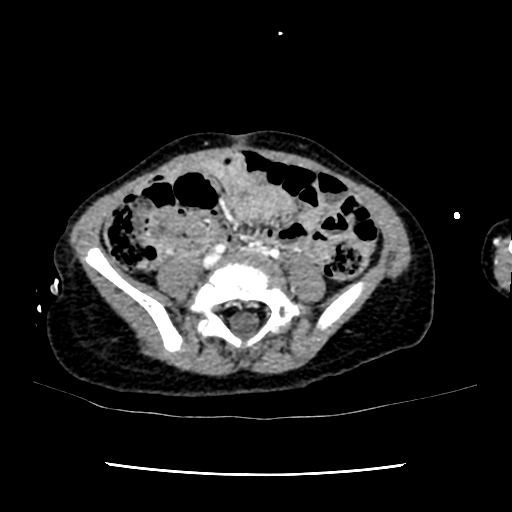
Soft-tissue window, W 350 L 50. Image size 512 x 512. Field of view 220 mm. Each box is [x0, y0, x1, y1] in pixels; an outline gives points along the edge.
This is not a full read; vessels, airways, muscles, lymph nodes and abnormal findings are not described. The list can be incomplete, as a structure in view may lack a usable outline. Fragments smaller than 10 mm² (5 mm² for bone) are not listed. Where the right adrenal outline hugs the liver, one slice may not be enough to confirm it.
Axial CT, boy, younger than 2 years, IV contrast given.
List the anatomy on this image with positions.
[{"structure": "large intestine", "location": ["outline 130,193 143,196 152,202 154,211 147,227 146,237 160,252 160,259 157,263 138,272 129,271 113,261 106,251 102,238 102,228 108,213 119,200", "[321, 240, 369, 280]"]},
{"structure": "small intestine", "location": ["outline 240,149 253,149 265,156 339,178 376,222 378,236 371,254 354,241 343,238 333,244 326,261 316,264 300,253 284,251 264,239 265,228 283,228 294,219 293,215 241,222 219,197 217,204 221,217 230,226 240,246 229,251 224,243 219,242 174,255 161,267 153,269 162,259 161,250 147,234 156,205 133,188 160,172 191,166"]},
{"structure": "bones", "location": ["outline 92,249 100,251 122,279 157,301 163,307 171,324 181,338 181,343 176,350 171,351 165,347 154,320 140,303 88,263 86,258", "outline 233,264 249,266 276,279 282,294 297,308 297,313 285,323 251,342 270,317 271,310 265,302 235,298 213,305 211,312 239,340 238,345 217,335 202,333 198,327 206,315 193,307 209,279 219,270", "outline 357,284 361,286 361,289 353,302 334,321 326,326 322,326 320,324 320,318 326,309 342,294"]},
{"structure": "skin surface", "location": ["outline 204,132 229,135 285,132 302,136 320,144 396,198 421,227 433,257 433,311 423,336 404,349 336,377 301,389 275,393 205,399 136,395 85,383 66,371 50,346 46,316 50,298 64,283 64,273 55,266 54,256 68,221 89,196 159,148 184,136", "[482, 226, 510, 287]"]}]